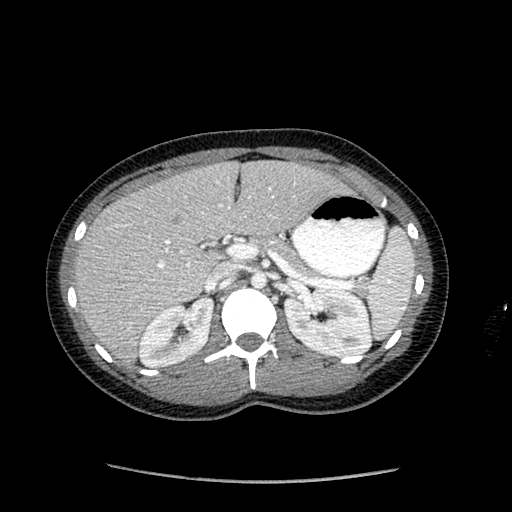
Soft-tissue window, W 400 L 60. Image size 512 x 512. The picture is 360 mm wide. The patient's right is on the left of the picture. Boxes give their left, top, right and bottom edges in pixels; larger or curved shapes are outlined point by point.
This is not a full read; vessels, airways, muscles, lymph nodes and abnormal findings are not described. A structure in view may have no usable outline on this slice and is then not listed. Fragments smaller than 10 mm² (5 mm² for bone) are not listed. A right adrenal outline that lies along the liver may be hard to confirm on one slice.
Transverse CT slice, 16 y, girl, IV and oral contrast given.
On this slice:
Spinal canal: outline (247, 333) (254, 333) (261, 338) (261, 343) (257, 348) (253, 350) (246, 350) (237, 343) (237, 339) (241, 335). Liver at outline (257, 160) (308, 166) (332, 176) (354, 192) (325, 197) (294, 225) (278, 233) (220, 233) (198, 242) (199, 248) (219, 260) (206, 277) (200, 293) (153, 314) (139, 334) (135, 361) (125, 363) (118, 359) (89, 327) (78, 299) (76, 261) (81, 242) (93, 221) (118, 199) (166, 178) (219, 162). The spleen is at outline (394, 225) (403, 229) (411, 245) (414, 260) (411, 292) (407, 307) (397, 325) (385, 338) (377, 341) (373, 336) (366, 293) (386, 246) (388, 232). Stomach: outline (342, 195) (360, 197) (375, 206) (385, 218) (386, 235) (381, 251) (368, 271) (357, 276) (337, 278) (312, 270) (298, 255) (290, 236) (295, 227) (322, 202). The pancreas is at outline (265, 236) (275, 236) (283, 239) (303, 264) (316, 274) (317, 277) (310, 278) (301, 275) (273, 248) (266, 245) (262, 245) (257, 240); outline (366, 276) (368, 278) (368, 281) (364, 288) (363, 296) (360, 296) (354, 290) (353, 284) (357, 280). The right kidney is at outline (201, 298) (210, 298) (213, 301) (209, 332) (205, 343) (194, 353) (176, 363) (155, 368) (145, 366) (139, 357) (139, 347) (142, 334) (150, 321) (167, 308) (175, 305) (187, 307). Left kidney: outline (317, 289) (346, 290) (362, 300) (371, 333) (371, 342) (366, 351) (344, 356) (326, 355) (310, 349) (295, 337) (286, 319) (284, 302) (289, 298) (309, 302). Bones: left=67, top=287, right=76, bottom=307; left=74, top=222, right=86, bottom=240; left=95, top=344, right=112, bottom=361; left=140, top=369, right=158, bottom=376; outline (240, 289) (263, 294) (271, 302) (276, 313) (275, 323) (267, 337) (264, 338) (251, 331) (242, 333) (235, 339) (237, 345) (249, 352) (257, 349) (265, 341) (270, 342) (274, 348) (274, 351) (269, 350) (258, 358) (255, 365) (254, 387) (250, 385) (249, 366) (244, 358) (231, 354) (212, 361) (205, 360) (207, 356) (222, 350) (233, 342) (226, 333) (222, 322) (222, 308) (224, 303); left=341, top=355, right=362, bottom=363; left=384, top=330, right=401, bottom=348; left=407, top=223, right=418, bottom=238; left=415, top=274, right=424, bottom=294. Skin surface: outline (254, 128) (303, 128) (339, 136) (367, 151) (415, 193) (433, 217) (447, 256) (449, 287) (437, 338) (422, 362) (402, 383) (379, 399) (350, 411) (314, 415) (254, 405) (218, 419) (178, 421) (133, 409) (92, 383) (75, 366) (56, 336) (46, 301) (46, 264) (56, 229) (80, 193) (121, 160) (183, 136); outline (495, 312) (499, 312) (501, 314) (501, 322) (495, 339) (492, 343) (488, 344) (484, 337) (485, 327) (489, 318).